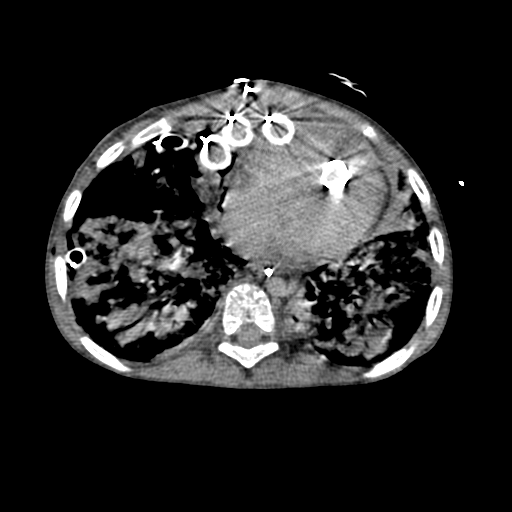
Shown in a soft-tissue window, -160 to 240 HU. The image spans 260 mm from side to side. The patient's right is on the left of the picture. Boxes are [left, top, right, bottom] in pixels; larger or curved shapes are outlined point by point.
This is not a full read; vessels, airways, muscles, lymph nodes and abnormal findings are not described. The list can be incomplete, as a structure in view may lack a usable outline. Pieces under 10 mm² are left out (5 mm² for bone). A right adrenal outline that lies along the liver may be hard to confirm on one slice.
Transverse CT slice, male aged 6, contrast-enhanced.
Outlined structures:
- Spinal canal: [237, 323, 260, 347]
- Right lung: outline 148,144 152,144 158,153 168,148 174,151 188,148 194,152 199,174 191,179 191,186 202,204 200,217 206,222 212,238 242,262 226,263 225,271 208,264 204,258 195,259 195,250 189,241 194,238 196,223 190,218 167,220 158,214 154,220 146,222 113,214 88,217 69,239 74,216 91,182 105,168 127,156 138,167 141,166; outline 75,300 82,300 88,305 102,302 107,306 108,309 105,313 95,316 95,322 103,324 121,347 133,343 148,334 152,334 158,340 164,340 173,335 178,336 180,339 176,344 165,348 147,361 136,361 119,357 94,340 78,323 72,306; [154, 235, 171, 254]; outline 187,278 197,280 199,282 200,287 199,294 202,297 206,296 214,303 211,313 203,320 195,331 189,334 184,330 186,324 188,322 193,321 192,312 198,306 198,303 193,298 190,298 180,303 175,302 175,295 179,288 183,285 181,280
- Left lung: outline 416,206 429,226 427,240 432,285 421,325 405,345 370,367 329,365 322,355 300,340 299,334 309,317 309,303 303,296 299,274 314,265 340,265 354,248 373,237 410,229 415,223
- Heart: outline 296,107 331,114 361,134 386,182 385,204 372,227 339,257 309,270 294,269 270,256 243,258 232,250 223,237 222,212 226,187 238,152 231,152 231,162 227,166 214,170 207,169 198,156 205,138 241,112
- Esophagus: [255, 259, 281, 280]
- Skeleton: [55, 257, 66, 298]; [64, 190, 80, 220]; outline 83,337 88,338 112,355 127,369 117,369 98,359 81,342 81,338; [97, 142, 123, 167]; outline 163,118 170,127 167,133 159,132 141,143 136,145 133,144 132,140 141,131; outline 224,342 232,346 239,346 245,349 250,349 259,345 264,345 273,342 277,345 277,348 274,351 261,357 251,366 246,367 237,359 219,349 219,346; [223, 284, 273, 334]; [363, 126, 374, 136]; outline 411,347 413,347 412,352 397,367 376,376 366,375 377,364 396,352 402,349 408,350; [408, 170, 429, 203]; [426, 287, 442, 325]; [429, 229, 443, 263]
- Outer skin contour: outline 258,80 297,86 356,108 395,138 418,165 439,205 451,250 451,301 439,337 426,352 393,375 367,383 318,387 241,389 152,381 115,372 86,358 58,328 48,303 45,281 52,224 79,167 110,131 146,110 230,84